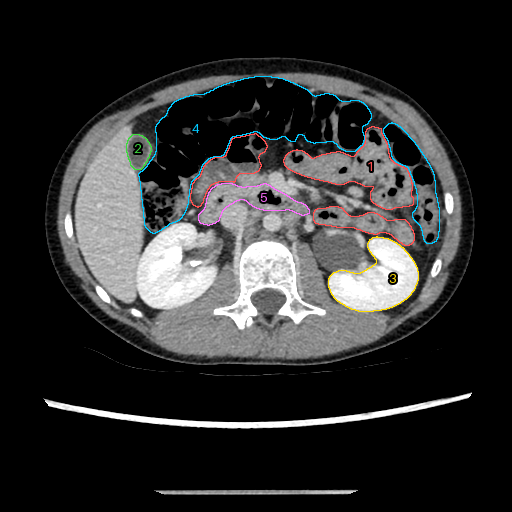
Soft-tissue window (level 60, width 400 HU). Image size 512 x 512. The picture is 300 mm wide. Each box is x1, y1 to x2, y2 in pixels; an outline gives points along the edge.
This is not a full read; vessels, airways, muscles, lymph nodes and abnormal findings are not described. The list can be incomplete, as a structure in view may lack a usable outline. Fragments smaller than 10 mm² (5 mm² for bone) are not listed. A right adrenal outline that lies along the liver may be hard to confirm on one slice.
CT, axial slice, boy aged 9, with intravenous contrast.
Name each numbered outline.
1: small intestine
2: gallbladder
3: left kidney
4: large intestine
5: duodenum
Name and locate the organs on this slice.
Spinal canal: x1=250 y1=287 x2=285 y2=313
Liver: outline [128, 123, 131, 129, 125, 140, 124, 152, 137, 179, 143, 230, 133, 275, 136, 298, 128, 304, 114, 298, 88, 268, 78, 244, 74, 221, 76, 195, 86, 170, 103, 146]
Gallbladder: x1=126 y1=134 x2=151 y2=169
Pancreas: x1=237 y1=174 x2=265 y2=185
Duodenum: outline [221, 183, 232, 183, 242, 187, 266, 183, 294, 200, 305, 204, 309, 209, 309, 213, 301, 215, 288, 209, 263, 210, 240, 199, 227, 206, 222, 211, 219, 220, 215, 223, 209, 225, 200, 223, 198, 214, 205, 206, 208, 192, 212, 187]
Small intestine: outline [254, 133, 260, 136, 267, 145, 265, 151, 258, 157, 261, 164, 259, 170, 254, 173, 240, 173, 234, 182, 219, 181, 212, 184, 207, 190, 201, 205, 198, 207, 193, 205, 190, 200, 192, 183, 200, 175, 205, 163, 214, 157, 224, 156, 232, 138]; outline [371, 126, 381, 128, 390, 158, 407, 169, 412, 183, 412, 205, 385, 209, 371, 201, 372, 186, 364, 186, 354, 181, 335, 184, 314, 179, 296, 173, 284, 165, 285, 155, 296, 149, 304, 151, 312, 158, 336, 151, 353, 156, 364, 144, 365, 131]; outline [329, 206, 341, 207, 351, 216, 374, 212, 387, 220, 405, 219, 413, 230, 414, 240, 411, 244, 404, 245, 385, 232, 373, 234, 353, 227, 336, 227, 315, 223, 313, 220, 314, 210]
Large intestine: outline [254, 76, 283, 78, 315, 96, 329, 93, 342, 101, 363, 102, 371, 118, 362, 127, 362, 145, 355, 151, 345, 151, 332, 141, 313, 143, 301, 134, 295, 141, 284, 136, 269, 139, 256, 131, 233, 136, 224, 154, 209, 158, 191, 182, 188, 204, 182, 217, 155, 233, 150, 232, 144, 225, 138, 173, 155, 153, 156, 124, 171, 104, 180, 98, 203, 94, 223, 84]; outline [391, 122, 400, 126, 415, 142, 433, 171, 439, 207, 439, 231, 436, 241, 432, 243, 424, 241, 421, 228, 412, 217, 412, 212, 417, 205, 417, 194, 410, 172, 406, 166, 392, 158, 388, 141, 383, 133, 383, 128]
Right kidney: outline [179, 222, 191, 223, 197, 230, 194, 245, 183, 251, 183, 259, 194, 267, 216, 263, 218, 271, 208, 289, 197, 298, 173, 308, 154, 308, 147, 305, 138, 293, 138, 263, 149, 242, 167, 227]
Left kidney: outline [376, 236, 388, 238, 404, 248, 417, 267, 417, 283, 406, 299, 392, 307, 373, 311, 351, 309, 333, 297, 328, 287, 328, 278, 338, 270, 359, 273, 373, 265, 376, 260, 369, 251, 367, 243]
Bones: x1=64 y1=215 x2=72 y2=237; x1=96 y1=286 x2=110 y2=302; x1=131 y1=309 x2=141 y2=315; outline [262, 241, 277, 242, 287, 248, 295, 264, 298, 295, 307, 304, 324, 310, 323, 315, 307, 314, 296, 323, 289, 316, 278, 313, 286, 301, 286, 296, 280, 289, 272, 287, 263, 287, 251, 294, 250, 301, 257, 313, 250, 317, 251, 324, 248, 326, 245, 324, 242, 329, 228, 315, 214, 313, 216, 308, 229, 306, 237, 300, 240, 290, 238, 265, 241, 255, 250, 245]; x1=431 y1=260 x2=441 y2=276; x1=445 y1=193 x2=453 y2=213
Skin surface: outline [266, 57, 318, 60, 364, 72, 401, 90, 428, 113, 457, 153, 471, 191, 473, 241, 465, 272, 444, 306, 420, 328, 390, 345, 351, 359, 314, 366, 204, 366, 161, 359, 131, 345, 99, 323, 75, 301, 61, 282, 50, 257, 45, 231, 46, 197, 52, 175, 63, 152, 80, 129, 100, 110, 131, 90, 170, 72, 205, 62]